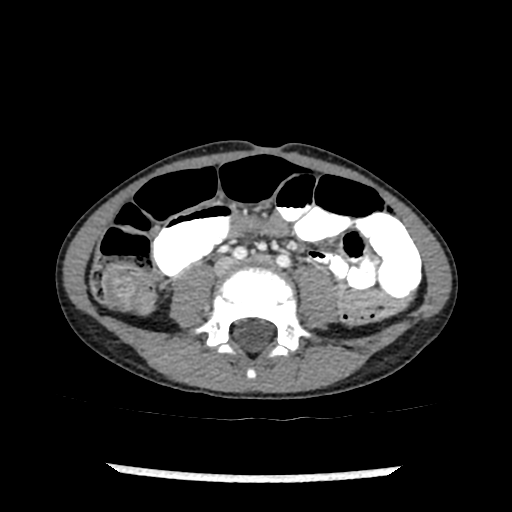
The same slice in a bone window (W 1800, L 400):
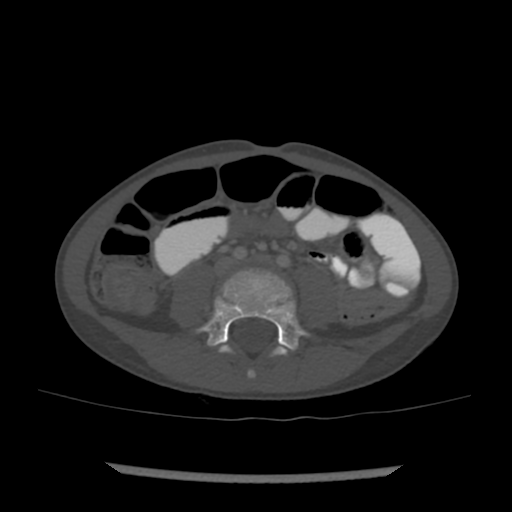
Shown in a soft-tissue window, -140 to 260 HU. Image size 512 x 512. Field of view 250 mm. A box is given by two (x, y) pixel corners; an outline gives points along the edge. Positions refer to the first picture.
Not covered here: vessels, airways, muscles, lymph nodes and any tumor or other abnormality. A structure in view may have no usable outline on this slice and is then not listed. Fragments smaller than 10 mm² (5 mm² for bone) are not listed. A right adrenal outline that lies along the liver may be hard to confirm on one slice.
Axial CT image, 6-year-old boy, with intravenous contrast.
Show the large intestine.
Outline (260, 152) (290, 158) (314, 171) (292, 175) (270, 199) (262, 203) (244, 205) (218, 195) (162, 223) (157, 223) (149, 214) (154, 262) (162, 275) (155, 307) (143, 315) (106, 309) (97, 301) (89, 286) (94, 252) (118, 209) (124, 202) (132, 201) (134, 191) (142, 183) (161, 172) (216, 165); outline (338, 284) (340, 284) (343, 287) (347, 296) (353, 302) (360, 306) (370, 309) (382, 309) (391, 306) (399, 306) (401, 309) (392, 315) (377, 319) (369, 323) (357, 326) (347, 325) (340, 319) (338, 314); 33.0 cm².
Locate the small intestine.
Outline (324, 172) (353, 178) (378, 189) (410, 235) (420, 259) (421, 281) (417, 293) (407, 305) (367, 306) (358, 303) (330, 269) (306, 254) (311, 249) (335, 250) (340, 243) (339, 235) (320, 241) (304, 241) (249, 231) (222, 241) (206, 256) (173, 276) (159, 267) (153, 241) (170, 220) (213, 203) (222, 203) (242, 214) (262, 218) (272, 212) (275, 197) (285, 182) (298, 175); 41.6 cm².
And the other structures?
- Bones: outline (250, 268) (269, 272) (295, 290) (295, 317) (308, 335) (300, 335) (297, 347) (288, 349) (285, 355) (271, 355) (279, 345) (278, 329) (273, 322) (257, 316) (239, 318) (229, 325) (226, 343) (231, 349) (230, 352) (218, 351) (220, 343) (215, 346) (208, 345) (209, 334) (206, 331) (196, 331) (212, 317) (215, 296) (225, 281) (236, 272); (248, 370)-(255, 377)
- Skin surface: outline (222, 141) (242, 142) (263, 152) (294, 144) (320, 148) (351, 162) (412, 203) (438, 231) (455, 265) (455, 301) (438, 335) (408, 363) (382, 379) (348, 391) (304, 399) (234, 399) (183, 391) (131, 373) (88, 346) (66, 319) (57, 294) (56, 265) (66, 236) (90, 207) (130, 178) (180, 152)